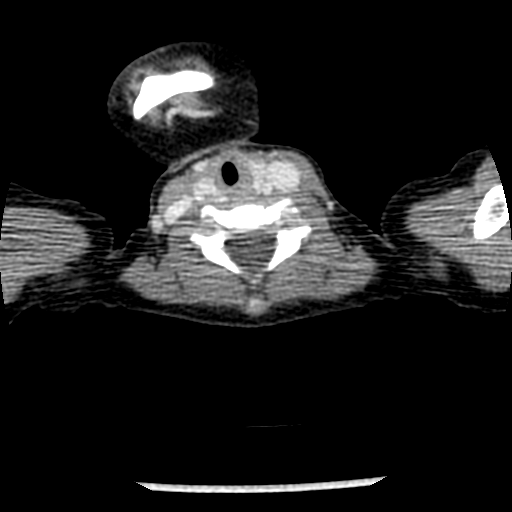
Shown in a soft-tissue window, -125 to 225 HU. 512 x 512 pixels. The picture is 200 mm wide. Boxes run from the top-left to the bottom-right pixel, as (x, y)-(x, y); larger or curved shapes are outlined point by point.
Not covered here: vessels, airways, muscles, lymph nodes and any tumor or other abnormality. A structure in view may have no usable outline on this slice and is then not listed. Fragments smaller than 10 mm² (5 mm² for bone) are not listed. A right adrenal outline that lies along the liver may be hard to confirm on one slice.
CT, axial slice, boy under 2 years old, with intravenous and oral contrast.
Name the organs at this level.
Spinal canal and esophagus.
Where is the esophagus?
At (231, 184)-(254, 197).
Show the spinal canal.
At (224, 230)-(276, 270).
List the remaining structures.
Bones: outline (181, 71) (196, 71) (207, 74) (211, 78) (212, 84) (204, 89) (174, 94) (150, 108) (139, 118) (136, 118) (134, 116) (133, 107) (143, 81) (148, 76) (171, 75); outline (281, 200) (285, 203) (278, 219) (280, 223) (273, 221) (271, 223) (262, 224) (258, 227) (238, 230) (239, 229) (237, 227) (226, 227) (218, 223) (211, 215) (206, 214) (202, 216) (202, 209) (207, 205) (212, 206) (217, 210) (229, 211) (236, 206) (242, 206) (246, 204) (261, 205) (266, 208); outline (219, 230) (226, 232) (221, 249) (236, 266) (238, 269) (237, 272) (232, 271) (223, 265) (220, 265) (209, 260) (202, 251) (206, 243) (204, 236) (211, 236); outline (300, 226) (306, 226) (309, 229) (309, 231) (300, 240) (299, 247) (291, 255) (286, 257) (271, 269) (269, 269) (269, 263) (278, 245) (278, 231) (284, 229) (290, 230); (473, 185)-(508, 239)
Skin surface: outline (190, 40) (221, 44) (246, 61) (259, 91) (261, 126) (258, 139) (291, 146) (308, 154) (320, 167) (338, 201) (378, 233) (382, 211) (399, 188) (417, 178) (442, 175) (464, 155) (484, 148) (499, 174) (509, 212) (511, 270) (504, 307) (500, 311) (484, 312) (460, 307) (440, 297) (408, 296) (263, 327) (209, 325) (100, 305) (85, 306) (70, 314) (31, 307) (14, 318) (10, 317) (4, 298) (0, 244) (11, 187) (16, 184) (44, 196) (76, 200) (107, 220) (114, 243) (121, 246) (146, 221) (152, 187) (165, 169) (113, 126) (107, 112) (110, 87) (120, 72) (139, 56) (165, 44)